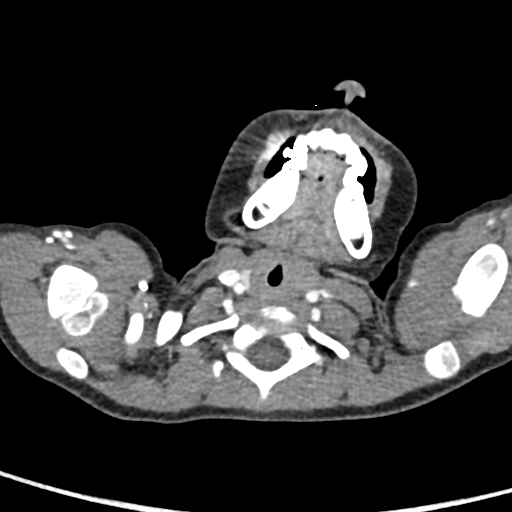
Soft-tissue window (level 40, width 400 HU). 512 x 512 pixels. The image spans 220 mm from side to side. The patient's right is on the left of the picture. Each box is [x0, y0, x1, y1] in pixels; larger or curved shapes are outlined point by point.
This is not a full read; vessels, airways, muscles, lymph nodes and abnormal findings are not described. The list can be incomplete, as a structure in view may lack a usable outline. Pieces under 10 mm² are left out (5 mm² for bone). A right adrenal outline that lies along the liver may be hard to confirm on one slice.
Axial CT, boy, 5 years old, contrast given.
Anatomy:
Spinal canal: [251, 339, 287, 369]. Esophagus: [259, 288, 286, 300]. Bones at outline 62,265 73,266 92,276 97,283 94,290 103,294 107,299 106,307 95,317 89,330 82,334 73,335 69,333 62,322 62,316 55,318 48,309 48,289 51,277; [57, 348, 87, 377]; [126, 313, 143, 343]; [156, 311, 181, 344]; outline 233,314 236,314 238,317 237,324 234,327 213,331 198,338 189,345 184,345 181,342 181,338 192,330 201,326 222,321; [214, 362, 221, 375]; outline 291,333 298,333 305,342 314,349 315,353 319,356 319,359 275,382 263,398 257,384 235,368 226,355 228,352 241,354 251,365 261,371 271,372 277,370 287,363 292,356 291,349 282,338 282,336; [233, 324, 265, 349]; outline 325,128 336,134 347,134 367,164 364,173 356,178 363,189 371,230 370,248 362,258 356,258 348,251 336,225 334,206 344,187 344,174 351,165 346,162 344,153 333,149 307,146 307,166 298,171 295,198 275,219 261,227 251,228 242,217 250,197 290,159 283,155 283,151 287,147 292,149 298,136; [262, 307, 293, 322]; outline 309,325 342,345 348,351 347,357 341,358 331,348 313,338 308,331; [425, 342, 458, 377]; outline 488,244 495,244 503,250 507,260 507,270 496,296 480,316 475,316 462,309 462,301 454,293 453,288 457,284 458,278 468,260 480,248. The skin surface is at outline 345,99 409,161 416,179 416,214 420,221 447,220 479,204 510,194 510,364 419,407 374,418 335,421 207,419 154,423 108,415 39,377 1,347 1,223 124,224 144,234 171,268 184,270 206,252 205,215 212,187 229,148 245,126 273,110 320,108.